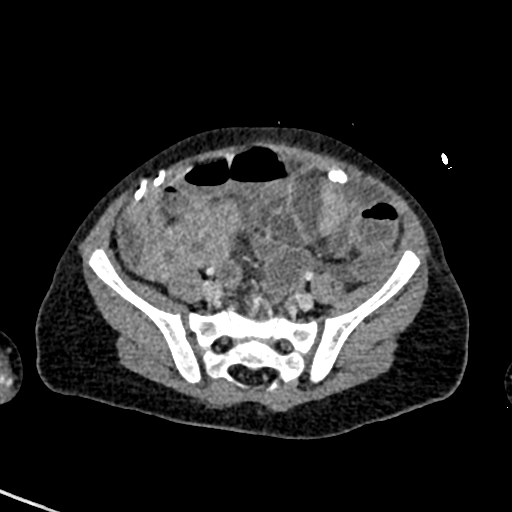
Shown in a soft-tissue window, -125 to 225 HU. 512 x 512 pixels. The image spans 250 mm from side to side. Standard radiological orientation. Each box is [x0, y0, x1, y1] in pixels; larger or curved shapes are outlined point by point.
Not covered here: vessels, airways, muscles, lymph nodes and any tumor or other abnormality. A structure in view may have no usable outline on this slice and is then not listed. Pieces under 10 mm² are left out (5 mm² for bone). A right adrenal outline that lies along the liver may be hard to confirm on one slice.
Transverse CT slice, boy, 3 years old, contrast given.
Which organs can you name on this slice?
Small bowel and large bowel.
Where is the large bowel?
Outline 256,144 274,149 287,161 291,180 285,193 276,196 228,193 216,197 198,197 177,213 170,211 162,203 163,190 190,166; [216, 259, 241, 289]; outline 255,236 267,238 287,246 302,248 311,255 313,266 305,272 303,286 292,291 279,302 272,302 266,294 267,279 264,272 264,263 256,257 251,241; outline 375,200 392,202 399,213 398,233 387,264 380,274 369,281 342,280 332,273 331,267 354,261 361,252 352,245 343,256 334,258 328,246 330,234 350,204 365,206.
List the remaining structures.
Small bowel: outline 282,150 365,178 391,199 375,198 364,204 351,201 331,229 309,244 292,243 263,229 243,230 226,257 207,267 181,270 163,282 142,277 124,263 116,224 126,203 142,188 181,168 160,194 161,205 173,215 184,212 197,199 227,195 282,196 290,190 293,182 292,167
Bone: outline 97,250 101,250 105,254 118,277 134,294 151,306 179,317 186,340 197,364 199,377 196,381 188,380 180,372 164,335 154,321 96,273 90,264 90,259; outline 222,312 233,312 255,322 284,319 296,324 314,323 316,332 313,342 300,355 303,362 300,372 285,380 275,367 263,365 254,368 240,361 227,367 226,372 231,379 213,376 204,358 207,352 224,356 238,345 253,339 251,336 234,337 222,334 209,345 201,345 190,326 190,316 212,316 with a hole 270,336 287,338 295,351 288,356 280,356 258,340; outline 407,251 413,253 419,262 412,274 393,295 366,315 348,334 327,373 318,380 313,379 312,364 327,320 354,310 380,290
Body surface (skin): outline 228,126 293,126 332,136 379,164 418,201 437,231 467,308 467,363 455,390 444,399 396,417 320,439 282,439 176,423 60,393 32,373 25,377 12,397 1,403 1,398 16,386 23,367 20,355 1,338 1,334 25,354 31,351 38,312 56,267 72,236 96,203 129,172 161,150 193,134